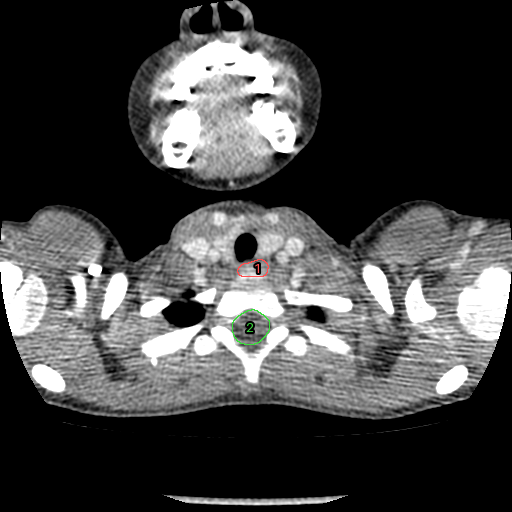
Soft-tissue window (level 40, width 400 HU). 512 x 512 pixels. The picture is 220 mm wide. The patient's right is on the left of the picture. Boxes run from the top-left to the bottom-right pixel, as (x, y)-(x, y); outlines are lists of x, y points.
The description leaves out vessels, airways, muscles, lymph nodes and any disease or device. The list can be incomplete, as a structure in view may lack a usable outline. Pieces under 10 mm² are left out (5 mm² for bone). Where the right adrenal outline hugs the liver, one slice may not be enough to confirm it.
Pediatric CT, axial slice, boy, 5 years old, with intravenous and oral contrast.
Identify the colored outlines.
1: esophagus
2: spinal canal
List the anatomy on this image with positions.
- Spinal canal: (232, 309)-(269, 344)
- Esophagus: (237, 259)-(268, 276)
- Left lung: (311, 309)-(320, 318)
- Bones: (1, 261)-(47, 335); (32, 364)-(65, 391); (72, 275)-(85, 307); (102, 274)-(126, 318); (140, 297)-(169, 317); outline (196, 325) (200, 326) (199, 330) (189, 340) (184, 348) (180, 347) (172, 353) (167, 353) (158, 356) (156, 358) (157, 362) (155, 364) (153, 364) (150, 361) (151, 357) (143, 351) (143, 345) (158, 336) (174, 330) (188, 328); (162, 106)-(200, 167); outline (238, 39) (241, 49) (248, 54) (259, 54) (267, 62) (267, 66) (273, 71) (271, 74) (272, 86) (278, 89) (278, 92) (249, 91) (247, 87) (256, 78) (255, 75) (227, 73) (219, 68) (211, 76) (204, 77) (194, 85) (187, 87) (189, 92) (196, 96) (192, 102) (166, 96) (176, 83) (172, 78) (174, 70) (186, 56) (217, 40) (226, 44) (234, 44); (194, 335)-(215, 355); (195, 288)-(216, 303); outline (281, 324) (285, 326) (288, 332) (264, 356) (259, 365) (257, 380) (254, 382) (249, 381) (247, 379) (247, 376) (245, 374) (246, 369) (242, 362) (242, 359) (220, 339) (216, 339) (211, 334) (212, 328) (218, 325) (228, 329) (232, 333) (235, 345) (243, 352) (247, 358) (251, 359) (259, 354) (260, 351) (268, 344) (266, 339) (270, 331); (217, 290)-(283, 317); outline (259, 100) (261, 100) (261, 104) (263, 106) (268, 103) (273, 104) (274, 113) (280, 112) (287, 116) (293, 126) (295, 133) (292, 145) (294, 150) (288, 152) (278, 151) (274, 149) (269, 140) (260, 133) (259, 128) (251, 119) (254, 114) (253, 105); outline (286, 289) (290, 291) (305, 292) (310, 294) (336, 295) (348, 299) (352, 305) (351, 308) (345, 312) (336, 311) (331, 308) (315, 304) (288, 303) (288, 300) (285, 297) (284, 292) (284, 290); (285, 336)-(308, 355); outline (305, 326) (311, 326) (323, 330) (331, 335) (334, 335) (347, 347) (347, 349) (345, 349) (343, 353) (341, 353) (337, 351) (332, 351) (324, 345) (312, 343) (306, 331) (303, 329); outline (367, 266) (374, 266) (378, 268) (385, 276) (387, 288) (390, 295) (389, 298) (391, 300) (393, 308) (391, 313) (388, 313) (382, 307) (366, 285) (366, 282) (364, 280) (364, 269); outline (415, 280) (417, 280) (420, 285) (419, 286) (425, 302) (428, 305) (434, 307) (436, 313) (431, 319) (427, 320) (426, 322) (413, 325) (406, 311) (407, 308) (405, 304) (405, 297) (408, 288); (436, 365)-(467, 393); outline (490, 267) (500, 267) (506, 270) (509, 275) (509, 283) (504, 313) (502, 320) (498, 323) (500, 325) (498, 335) (494, 339) (484, 339) (474, 333) (470, 333) (461, 323) (461, 319) (457, 315) (457, 308) (459, 304) (458, 298) (463, 289) (470, 287) (478, 290) (480, 287) (477, 280) (482, 272)
- Skin surface: outline (235, 13) (302, 50) (315, 67) (321, 88) (315, 129) (301, 151) (261, 187) (260, 192) (266, 200) (301, 211) (329, 233) (342, 238) (357, 233) (386, 211) (411, 201) (429, 201) (460, 212) (510, 222) (510, 307) (483, 372) (461, 399) (386, 420) (354, 419) (276, 405) (227, 406) (164, 417) (112, 418) (59, 407) (49, 401) (34, 383) (1, 308) (1, 224) (22, 219) (50, 206) (63, 205) (97, 218) (130, 252) (146, 252) (159, 244) (198, 205) (201, 196) (192, 187) (159, 169) (139, 148) (128, 120) (130, 87) (142, 63) (184, 26) (226, 18)